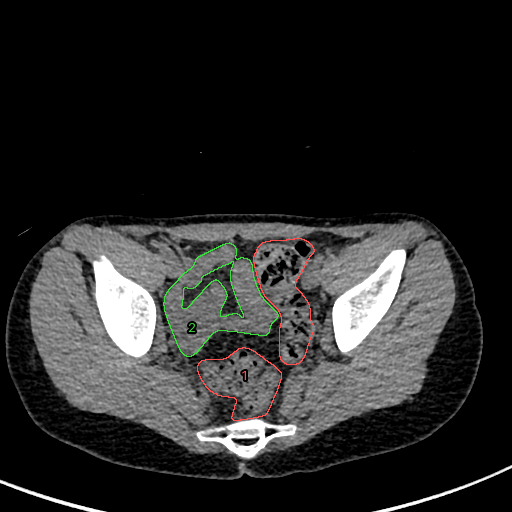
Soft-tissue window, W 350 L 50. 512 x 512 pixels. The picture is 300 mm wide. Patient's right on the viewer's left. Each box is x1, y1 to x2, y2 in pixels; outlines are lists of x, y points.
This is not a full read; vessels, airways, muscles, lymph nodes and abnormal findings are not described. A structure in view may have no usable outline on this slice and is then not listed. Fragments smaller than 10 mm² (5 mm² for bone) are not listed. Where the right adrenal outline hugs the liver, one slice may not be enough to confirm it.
CT, axial slice, female aged 14.
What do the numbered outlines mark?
1: large bowel
2: small bowel
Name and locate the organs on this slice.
Small bowel: outline [229, 242, 236, 248, 237, 259, 250, 260, 259, 292, 278, 316, 266, 335, 218, 330, 196, 353, 186, 356, 180, 351, 168, 323, 164, 296, 198, 256] with a hole [232, 261, 230, 281, 242, 317, 237, 313, 220, 315, 227, 294, 216, 279, 186, 308, 181, 306, 185, 287, 195, 287, 204, 275]; area 23.4 cm²
Large bowel: outline [242, 347, 255, 351, 273, 364, 281, 372, 281, 379, 265, 415, 233, 420, 231, 416, 236, 400, 210, 391, 201, 380, 197, 365, 201, 360, 225, 358]; outline [294, 238, 308, 241, 314, 249, 295, 282, 295, 286, 309, 304, 313, 332, 302, 360, 296, 364, 286, 364, 279, 356, 281, 317, 260, 288, 253, 256, 262, 242]; area 30.3 cm²
Bone: outline [102, 256, 118, 273, 142, 287, 153, 300, 156, 319, 152, 342, 148, 350, 140, 356, 130, 355, 122, 350, 109, 335, 102, 320, 95, 296, 94, 273, 94, 262, 100, 262]; outline [249, 420, 260, 420, 273, 426, 290, 425, 294, 426, 295, 430, 291, 435, 271, 438, 262, 448, 250, 457, 239, 455, 221, 442, 207, 440, 202, 441, 197, 435, 199, 429, 202, 430, 210, 426, 226, 426, 228, 424] with a hole [265, 426, 277, 428, 280, 431, 265, 437, 263, 431] with a hole [256, 436, 260, 438, 258, 442, 250, 446, 236, 447, 230, 439, 232, 437]; outline [394, 250, 403, 250, 405, 260, 393, 299, 386, 312, 366, 336, 355, 347, 343, 352, 335, 339, 332, 321, 333, 306, 341, 295, 371, 275]
Body surface (skin): outline [374, 212, 414, 214, 432, 223, 445, 235, 467, 268, 481, 320, 482, 351, 473, 385, 459, 409, 421, 441, 397, 451, 322, 471, 277, 478, 213, 481, 153, 473, 103, 461, 53, 438, 26, 411, 2, 350, 6, 315, 16, 283, 30, 259, 72, 222, 109, 214, 150, 218, 199, 214, 291, 214, 334, 218]